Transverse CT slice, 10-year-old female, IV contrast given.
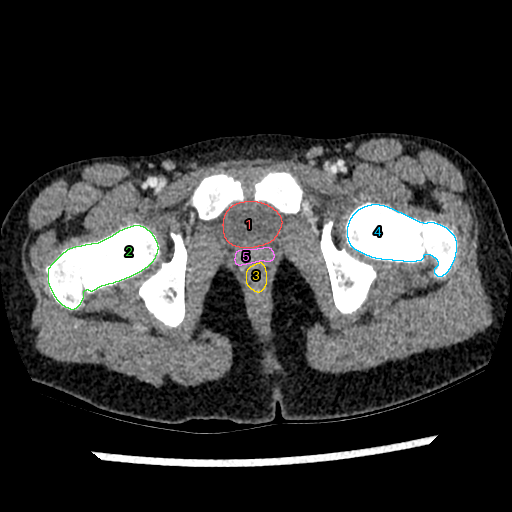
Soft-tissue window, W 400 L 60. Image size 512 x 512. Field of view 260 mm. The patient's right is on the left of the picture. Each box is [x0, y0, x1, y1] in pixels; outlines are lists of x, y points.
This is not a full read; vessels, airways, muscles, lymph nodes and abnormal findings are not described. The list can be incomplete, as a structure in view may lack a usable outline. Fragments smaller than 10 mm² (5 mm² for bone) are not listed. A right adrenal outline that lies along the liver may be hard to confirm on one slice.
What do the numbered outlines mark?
1: urinary bladder
2: right proximal femur
3: rectum
4: left proximal femur
5: uterus and cervix
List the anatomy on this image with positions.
Right proximal femur: outline 133,225 145,227 154,236 158,249 153,261 129,277 92,291 85,290 80,304 74,309 62,305 48,283 50,265 69,248 97,243
Urinary bladder: [222, 201, 282, 247]
Uterus and cervix: [234, 247, 274, 265]
Rectum: [246, 262, 266, 292]
Left proximal femur: outline 371,204 384,205 420,222 434,222 446,227 456,240 455,257 448,271 437,276 434,268 438,262 429,254 425,254 421,260 403,261 375,258 354,249 347,237 349,220 358,209
Other bones: outline 172,233 181,237 187,254 184,276 184,317 174,327 166,325 158,319 146,307 143,298 139,294 142,284 154,275 163,263 171,261 175,250; [192, 174, 243, 219]; [254, 172, 302, 213]; outline 330,221 332,222 330,236 335,248 338,251 344,249 353,258 370,265 376,274 365,299 351,313 343,313 335,306 329,274 320,247 324,226
Outer skin contour: outline 381,132 430,138 462,154 486,182 510,231 510,300 491,353 477,373 418,401 364,417 322,423 277,420 262,425 222,421 164,424 125,417 53,390 30,373 1,300 0,240 1,218 37,178 79,160 154,154 219,137 286,134 339,138